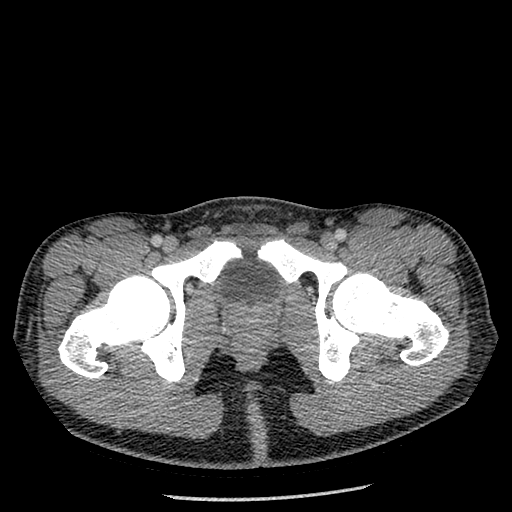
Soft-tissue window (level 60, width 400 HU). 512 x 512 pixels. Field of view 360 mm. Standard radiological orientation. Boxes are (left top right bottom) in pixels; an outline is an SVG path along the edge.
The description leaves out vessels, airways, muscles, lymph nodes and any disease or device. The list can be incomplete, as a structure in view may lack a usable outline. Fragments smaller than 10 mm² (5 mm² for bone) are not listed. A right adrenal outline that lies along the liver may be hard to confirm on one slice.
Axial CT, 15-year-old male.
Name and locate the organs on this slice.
| Organ or tissue | Where |
|---|---|
| Urinary bladder | outline M240 257L259 258L268 262L277 270L282 281V291L276 301L265 307L242 310L228 307L217 300L215 287L223 267L228 262Z |
| Rectum | outline M243 334H256L261 336L265 341L263 355L260 362L255 367H248L244 364L234 351V342L236 338Z |
| Prostate | outline M262 309H271L274 316V322L271 326L266 329L259 331H240L230 327L226 321V315L230 312L253 311Z |
| Right proximal femur | outline M135 276L151 280L164 292L169 303L165 325L148 338H130L117 344L101 342L93 360L104 361L106 370L97 377L76 372L62 361L58 351L66 331L76 316L102 309L114 287Z |
| Left proximal femur | outline M360 273L378 279L393 294L427 305L447 330V340L436 355L418 365H409L400 357L403 351L414 345L409 336L392 338L375 332H356L338 320L333 308L334 293L345 279Z |
| Other bones | outline M214 242H232L238 248L240 255L229 258L212 281H203L194 275L184 279L182 290L185 315L181 343L184 372L177 381H168L157 372L150 357L140 348L144 339L151 338L166 325L172 324L176 316L175 302L170 290L153 277L152 271L158 266L191 258Z; outline M275 240H282L303 254L320 261L340 263L347 270L340 280L331 285L324 307V313L328 318L335 317L359 338L349 354V369L338 381L327 378L318 367L320 346L315 315L319 296L318 278L312 271L306 270L296 280L288 282L270 261L258 255L263 245Z |
| Outer skin contour | outline M231 196H261L316 208L391 204L431 214L456 230L477 262L495 327V343L489 359L465 401L425 427L374 449L322 463L276 469L211 471L163 465L103 449L70 431L34 383L14 336L20 287L37 248L57 229L83 218L112 212L165 214Z |